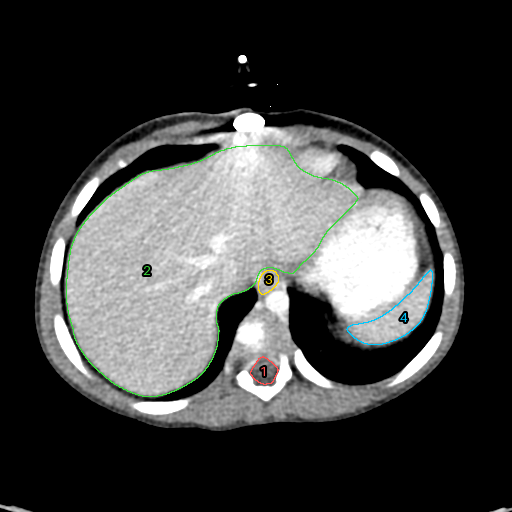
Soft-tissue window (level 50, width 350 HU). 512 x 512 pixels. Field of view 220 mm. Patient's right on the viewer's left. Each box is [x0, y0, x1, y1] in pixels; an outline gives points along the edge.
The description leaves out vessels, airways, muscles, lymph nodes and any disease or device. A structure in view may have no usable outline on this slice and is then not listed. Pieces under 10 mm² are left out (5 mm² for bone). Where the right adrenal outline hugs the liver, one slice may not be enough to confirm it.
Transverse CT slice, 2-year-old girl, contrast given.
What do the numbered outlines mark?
1: spinal canal
2: liver
3: esophagus
4: spleen
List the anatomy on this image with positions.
[{"structure": "spinal canal", "location": ["outline 262,356 271,361 278,369 271,383 260,383 255,380 250,374 250,371 258,358"]},
{"structure": "right lung", "location": ["outline 160,146 199,146 207,147 208,149 189,159 142,169 136,172 116,185 85,214 84,213 87,204 95,192 111,176 130,165 146,152", "outline 244,294 251,294 254,297 254,301 251,307 238,322 229,347 222,357 219,370 209,381 206,383 201,383 201,379 215,361 220,348 222,338 222,308 229,301"]},
{"structure": "left lung", "location": ["outline 292,297 312,301 318,306 323,339 331,346 341,366 343,355 353,361 368,359 375,366 379,360 390,358 411,344 431,320 436,309 437,315 429,338 404,365 379,379 353,383 323,373 308,360 292,335 290,327", "outline 344,148 350,148 365,156 378,168 380,168 397,179 407,189 408,193 402,193 400,191 384,185 367,185 364,183 360,176 361,172 358,164 350,154 344,150"]},
{"structure": "heart", "location": ["outline 306,146 318,146 339,152 351,164 353,168 353,175 349,178 339,179 330,175 317,174 302,167 295,158 294,154"]},
{"structure": "esophagus", "location": ["[258, 270, 278, 294]"]},
{"structure": "liver", "location": ["outline 246,145 284,146 301,169 342,183 358,198 293,273 264,268 251,287 228,296 218,305 217,346 208,366 197,378 157,396 142,396 119,387 88,361 74,338 66,303 66,278 70,248 77,231 108,196 138,175 190,164 220,150"]},
{"structure": "spleen", "location": ["outline 430,269 432,271 432,283 426,311 420,322 408,333 386,343 367,344 357,340 347,331 347,327 352,324 373,320 390,310 412,290"]},
{"structure": "stomach", "location": ["outline 377,192 395,194 410,206 419,235 420,270 413,285 383,312 362,321 342,322 330,300 301,284 297,273 317,253 337,223 361,201"]},
{"structure": "bones", "location": ["[50, 238, 64, 284]", "outline 57,315 60,316 63,320 78,353 81,364 86,373 77,368 62,349 54,327 54,319", "[72, 178, 98, 215]", "outline 179,400 186,400 186,405 181,409 166,414 146,413 134,407 134,404 140,402 171,402", "outline 283,355 287,358 287,363 291,371 291,376 284,383 281,389 269,399 264,400 254,393 243,388 239,384 236,377 240,372 245,370 251,377 254,385 274,385 276,383 276,376 280,367 280,359", "outline 247,322 251,324 254,322 262,324 261,328 263,330 263,338 259,340 261,346 255,350 254,347 247,345 237,339 239,328", "[294, 350, 330, 387]", "[371, 151, 399, 175]", "outline 438,332 441,334 441,339 435,351 429,359 409,377 400,382 391,384 405,367 423,349 432,337", "[420, 194, 439, 226]", "[444, 253, 455, 294]"]},
{"structure": "skin surface", "location": ["outline 236,109 250,109 268,115 320,112 364,128 392,146 415,168 435,193 447,216 457,243 463,277 462,309 453,340 443,357 424,377 368,411 334,421 270,423 228,430 161,427 118,414 88,399 57,373 42,349 34,313 40,255 58,208 82,172 114,140 147,121 176,113 216,113"]}]